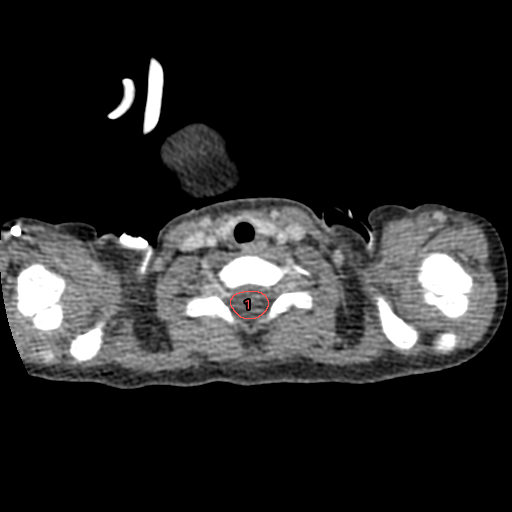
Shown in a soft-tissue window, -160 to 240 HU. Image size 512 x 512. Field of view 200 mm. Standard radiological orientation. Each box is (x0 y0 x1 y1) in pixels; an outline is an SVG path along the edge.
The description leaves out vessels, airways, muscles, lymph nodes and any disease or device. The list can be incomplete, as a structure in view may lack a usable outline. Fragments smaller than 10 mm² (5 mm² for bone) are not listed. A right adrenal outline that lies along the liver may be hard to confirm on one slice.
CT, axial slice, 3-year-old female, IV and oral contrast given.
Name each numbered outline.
1: spinal canal
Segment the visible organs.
Spinal canal: (230 291 268 318)
Esophagus: (251 236 274 254)
Bones: (17 264 64 330); (70 329 99 360); (186 297 230 319); (220 256 288 287); (271 292 311 313); outline M381 300H383L387 304L395 316L415 332L416 339L410 347L406 349L399 347L387 336L384 330L379 305Z; (418 254 471 317); (439 334 455 348)
Skin surface: outline M186 124H203L219 132L241 161L249 185L257 193L298 202L320 215L328 224H338L353 233L364 231L372 215L388 206L437 204L470 212L486 220L510 251L506 304L510 308L489 342L478 353L452 367L371 383H209L126 388L56 381L36 374L22 358L10 325L1 311V307H5L0 276L1 224L20 218L75 222L105 232L138 236L153 243L156 233L178 214L180 207L178 195L160 159V141L173 128Z